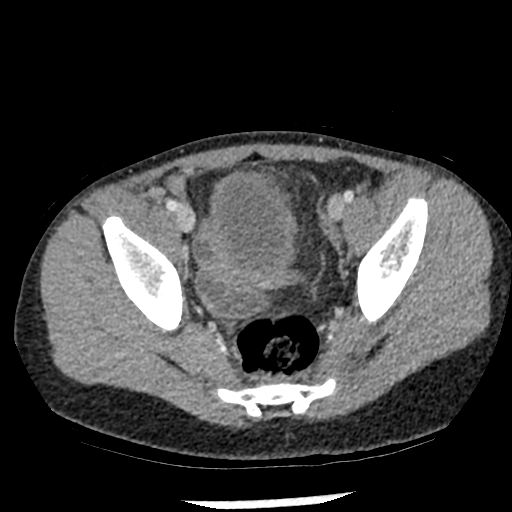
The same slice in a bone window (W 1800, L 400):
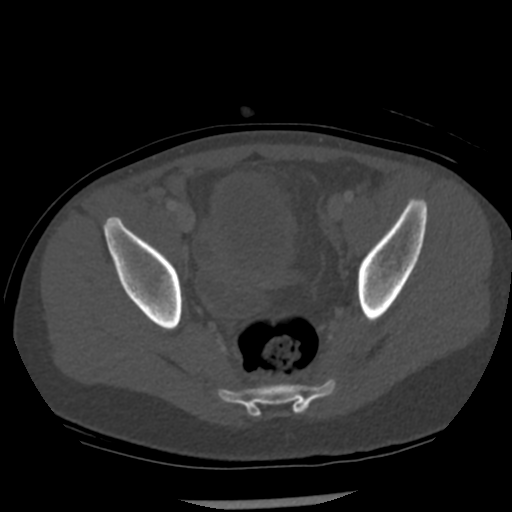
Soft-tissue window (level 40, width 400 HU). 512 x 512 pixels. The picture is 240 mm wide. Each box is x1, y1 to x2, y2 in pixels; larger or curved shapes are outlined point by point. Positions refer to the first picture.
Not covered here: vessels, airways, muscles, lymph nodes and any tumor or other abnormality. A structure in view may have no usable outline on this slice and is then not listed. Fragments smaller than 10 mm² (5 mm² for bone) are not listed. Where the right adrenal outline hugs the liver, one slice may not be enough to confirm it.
Pediatric CT, axial slice, 7-year-old girl, IV contrast given.
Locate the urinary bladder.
Outline [246, 170, 265, 174, 277, 184, 291, 216, 294, 238, 291, 261, 285, 269, 274, 273, 256, 275, 237, 271, 226, 264, 216, 244, 211, 211, 214, 188, 224, 176].
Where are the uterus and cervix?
Outline [289, 268, 298, 268, 304, 272, 307, 276, 307, 282, 304, 284, 274, 289, 262, 289, 252, 283, 246, 277, 247, 275, 265, 276, 276, 274, 285, 271].
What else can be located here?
- Small intestine: outline [170, 172, 181, 172, 187, 177, 187, 194, 183, 199, 179, 199, 174, 196, 168, 190, 164, 183, 164, 176]; outline [207, 213, 209, 213, 212, 236, 220, 259, 229, 269, 240, 274, 268, 297, 270, 305, 268, 309, 241, 319, 222, 319, 211, 317, 204, 308, 193, 284, 197, 264, 192, 257, 190, 242, 201, 217]
- Rectum: outline [280, 312, 301, 312, 310, 317, 321, 336, 319, 354, 311, 367, 296, 380, 252, 380, 240, 370, 234, 336, 247, 320, 262, 314]
- Bones: outline [111, 216, 120, 218, 129, 230, 163, 254, 175, 268, 181, 288, 182, 311, 180, 320, 173, 329, 164, 329, 151, 321, 122, 287, 103, 230, 105, 221]; outline [329, 379, 335, 382, 333, 391, 328, 395, 312, 400, 306, 409, 299, 413, 293, 411, 293, 401, 277, 404, 263, 404, 257, 402, 255, 405, 261, 413, 258, 416, 253, 416, 247, 412, 244, 405, 224, 401, 218, 395, 219, 389, 239, 392, 277, 384, 310, 387, 320, 386]; outline [411, 198, 423, 199, 427, 204, 427, 221, 421, 250, 410, 276, 393, 303, 382, 315, 370, 321, 359, 304, 358, 268]
- Skin surface: outline [246, 130, 317, 132, 425, 158, 460, 177, 510, 225, 510, 302, 475, 385, 456, 413, 436, 431, 405, 443, 351, 454, 273, 461, 216, 461, 152, 449, 85, 428, 55, 411, 39, 390, 20, 353, 14, 319, 25, 268, 55, 214, 85, 186, 114, 170, 185, 142]